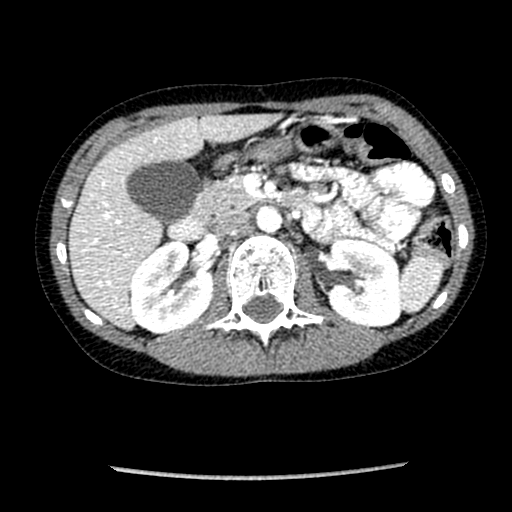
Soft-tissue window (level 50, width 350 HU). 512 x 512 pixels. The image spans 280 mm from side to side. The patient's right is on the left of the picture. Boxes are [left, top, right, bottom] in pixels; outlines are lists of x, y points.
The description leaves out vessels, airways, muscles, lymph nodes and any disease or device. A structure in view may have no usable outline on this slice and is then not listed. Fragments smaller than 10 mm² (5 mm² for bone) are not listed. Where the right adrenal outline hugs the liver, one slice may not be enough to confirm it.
Transverse CT slice, 12 y, male, IV and oral contrast given.
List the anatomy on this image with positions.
[{"structure": "spinal canal", "location": ["[246, 297, 279, 321]"]},
{"structure": "liver", "location": ["outline 275,114 281,117 240,139 226,142 204,139 201,149 193,155 154,158 133,165 125,172 122,188 126,200 135,210 161,224 163,232 158,243 141,259 128,279 127,298 133,328 120,327 93,310 74,278 69,234 82,187 97,162 116,145 187,116"]},
{"structure": "gallbladder", "location": ["outline 164,159 183,161 190,165 197,175 197,191 189,211 185,216 171,222 160,221 138,209 130,201 125,190 125,180 132,169"]},
{"structure": "spleen", "location": ["[401, 255, 443, 312]"]},
{"structure": "stomach", "location": ["[249, 136, 292, 161]", "[294, 121, 340, 153]"]},
{"structure": "pancreas", "location": ["[199, 175, 256, 222]"]},
{"structure": "duodenum", "location": ["outline 200,193 201,195 197,204 197,212 206,223 205,230 202,236 194,241 189,242 172,239 168,234 168,228 171,225 180,222 188,215", "[214, 153, 236, 168]", "outline 294,201 312,204 320,210 321,218 314,227 307,228 304,226 304,213 301,210 290,205 290,203"]},
{"structure": "small intestine", "location": ["[286, 188, 306, 201]", "outline 403,161 420,167 433,182 434,195 422,207 419,219 393,252 366,239 341,237 330,244 323,244 309,236 308,231 319,226 324,210 338,199 341,189 334,181 298,179 289,173 291,164 341,166 370,174 382,166"]},
{"structure": "large intestine", "location": ["[342, 120, 412, 164]", "[414, 209, 454, 261]"]},
{"structure": "right kidney", "location": ["outline 171,242 181,243 187,248 187,259 175,275 175,286 180,288 197,274 209,270 213,279 212,291 207,307 195,320 178,329 156,333 140,325 133,316 131,282 135,271 145,259"]},
{"structure": "left kidney", "location": ["outline 342,239 373,244 394,260 401,310 391,324 364,325 343,317 331,307 329,298 332,288 338,285 350,288 355,281 350,271 338,268 332,259 332,247"]},
{"structure": "skeleton", "location": ["[56, 243, 66, 263]", "[85, 310, 101, 324]", "outline 253,236 268,236 287,248 294,262 296,275 294,305 303,312 320,316 320,322 303,325 293,323 288,328 281,325 270,331 266,342 258,332 247,328 226,330 218,326 208,327 224,318 232,308 230,262 234,252 with a hole 250,296 274,296 283,304 284,309 269,323 260,324 241,310 242,304", "[433, 292, 446, 308]", "[442, 174, 454, 193]", "[458, 225, 468, 247]"]},
{"structure": "outer skin contour", "location": ["outline 330,76 368,80 403,96 451,145 475,182 485,215 485,258 473,291 444,335 425,353 400,367 329,381 176,385 127,377 90,358 51,307 38,275 34,247 42,192 54,166 73,139 110,107 159,88 201,83 267,84"]}]